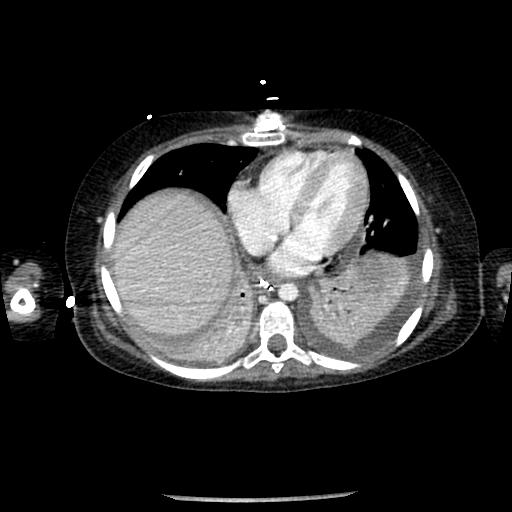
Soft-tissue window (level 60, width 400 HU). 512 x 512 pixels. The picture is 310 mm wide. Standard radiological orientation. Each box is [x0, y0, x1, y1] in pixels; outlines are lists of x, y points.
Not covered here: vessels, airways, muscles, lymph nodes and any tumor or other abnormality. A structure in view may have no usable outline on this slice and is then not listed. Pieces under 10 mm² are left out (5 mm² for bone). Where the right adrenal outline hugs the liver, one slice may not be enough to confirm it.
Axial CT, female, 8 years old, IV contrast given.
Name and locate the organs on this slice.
Spinal canal at outline 275,333 282,335 286,339 286,348 282,350 271,350 266,348 266,342. The right lung is at outline 194,144 254,148 257,152 237,173 229,186 225,200 220,203 193,187 167,185 146,193 128,207 125,206 129,193 159,158 173,150. Left lung: outline 364,148 373,152 389,167 415,216 417,241 412,253 400,255 369,245 368,230 372,219 370,216 366,221 365,218 370,205 370,181 366,167 357,154 358,150. Heart at outline 304,146 331,146 352,152 367,172 370,198 365,215 350,241 308,276 290,281 259,270 248,260 230,222 227,196 236,178 254,161 277,150. The esophagus is at outline 257,273 267,274 275,279 276,289 273,293 262,293 254,290 252,276. The liver is at outline 165,191 181,192 208,208 223,226 232,254 231,281 223,303 199,328 178,335 154,333 134,322 122,304 113,271 116,241 126,218 148,198. Skeleton at outline 20,288 25,288 34,300 35,306 28,314 21,314 15,312 10,306 10,302 13,296; outline 102,267 107,270 114,284 121,307 119,312 114,309 106,295 101,277; outline 110,213 112,213 114,217 115,230 113,240 110,246 107,248 104,245 103,230 105,222; [130, 156, 152, 187]; outline 152,357 172,365 198,369 222,368 230,366 238,361 239,363 230,371 220,376 197,379 187,378 175,374 161,366; outline 248,132 281,132 283,134 283,141 277,144 249,145 246,144 242,139 242,136; outline 275,302 285,305 289,310 293,322 293,342 306,354 314,352 356,365 349,369 340,370 320,365 311,357 308,364 294,357 289,357 280,362 283,365 277,372 272,367 272,364 275,363 265,359 261,359 248,368 245,367 244,359 256,350 261,343 259,322 262,312 269,304 with a hole 274,333 282,334 287,342 287,349 278,358 266,346 268,338; [348, 136, 360, 144]; outline 418,308 421,308 421,313 416,324 409,335 399,344 397,342 397,339 400,330 409,317; outline 399,175 404,177 408,182 416,197 418,205 417,213 413,209 400,183 398,176; outline 427,250 430,250 432,254 433,264 431,274 428,280 424,281 422,275 422,264. Outer skin contour at outline 267,107 366,110 393,118 418,133 444,160 461,185 482,246 489,250 510,247 510,298 500,324 495,329 477,331 443,357 388,375 348,385 285,393 196,391 131,377 98,361 66,320 42,340 28,341 16,336 1,299 0,256 3,252 22,248 40,250 52,256 62,252 78,188 91,166 111,143 141,122 163,114.